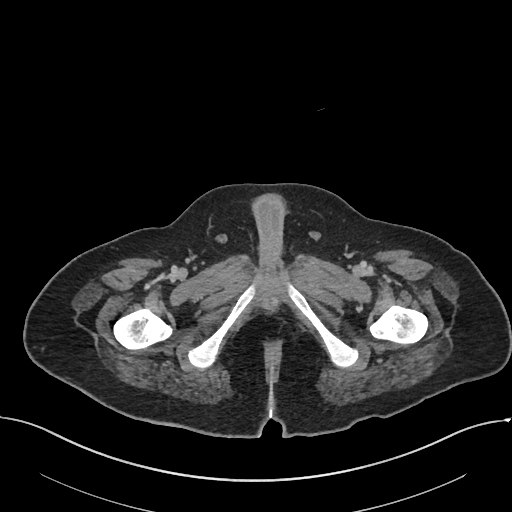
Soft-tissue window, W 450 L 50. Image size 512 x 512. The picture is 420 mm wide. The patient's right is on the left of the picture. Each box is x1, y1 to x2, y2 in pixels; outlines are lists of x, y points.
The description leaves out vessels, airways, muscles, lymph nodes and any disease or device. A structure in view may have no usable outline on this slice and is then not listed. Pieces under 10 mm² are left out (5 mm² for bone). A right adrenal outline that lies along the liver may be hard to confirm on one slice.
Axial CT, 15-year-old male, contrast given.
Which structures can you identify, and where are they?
[{"structure": "right proximal femur", "location": ["x1=113 y1=308 x2=172 y2=349"]},
{"structure": "left proximal femur", "location": ["x1=369 y1=305 x2=428 y2=343"]},
{"structure": "other bones", "location": ["outline [250, 287, 253, 289, 251, 299, 223, 335, 212, 362, 204, 367, 194, 365, 189, 359, 189, 353, 211, 337, 222, 326, 241, 295]", "outline [290, 287, 293, 287, 303, 296, 309, 308, 331, 334, 357, 352, 357, 358, 353, 363, 344, 366, 337, 364, 332, 359, 320, 333, 290, 296]"]},
{"structure": "skin surface", "location": ["outline [283, 182, 322, 188, 369, 218, 422, 230, 462, 252, 479, 269, 510, 316, 510, 361, 491, 375, 456, 385, 393, 415, 364, 419, 336, 433, 294, 437, 287, 435, 276, 423, 268, 423, 257, 436, 241, 439, 213, 437, 128, 417, 47, 373, 30, 358, 24, 345, 24, 323, 28, 311, 46, 283, 73, 258, 125, 234, 165, 226, 195, 200, 215, 188, 230, 184]"]}]